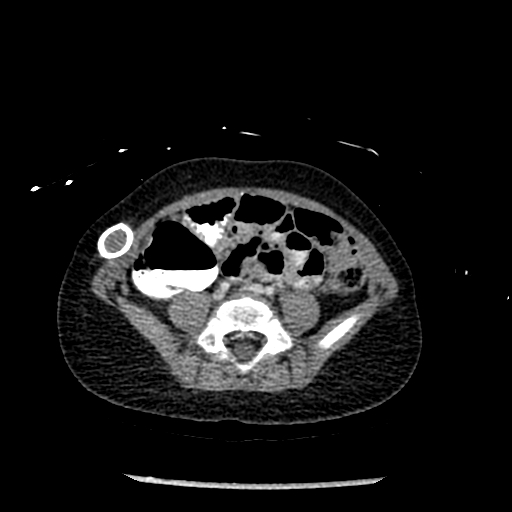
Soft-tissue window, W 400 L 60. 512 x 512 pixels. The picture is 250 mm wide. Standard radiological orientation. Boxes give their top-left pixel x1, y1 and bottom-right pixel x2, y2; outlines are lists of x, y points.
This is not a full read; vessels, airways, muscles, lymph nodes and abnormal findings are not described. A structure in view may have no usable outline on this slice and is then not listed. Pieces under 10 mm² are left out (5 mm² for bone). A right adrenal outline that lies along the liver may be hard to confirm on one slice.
Pediatric CT, axial slice, male, younger than 2 years, IV and oral contrast given.
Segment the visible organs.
Small bowel: outline [240, 191, 258, 192, 335, 217, 359, 246, 365, 263, 346, 262, 333, 267, 314, 291, 277, 283, 241, 283, 223, 276, 204, 289, 182, 291, 165, 299, 146, 296, 136, 289, 130, 277, 131, 263, 151, 222, 193, 204]; area 41.3 cm². The large bowel is at x1=318 y1=264 x2=367 y2=297; area 2.9 cm². Bone at outline [243, 297, 249, 297, 266, 305, 272, 313, 270, 319, 276, 319, 279, 322, 291, 342, 291, 345, 282, 351, 264, 354, 244, 371, 237, 365, 248, 365, 257, 356, 268, 341, 264, 333, 251, 329, 246, 331, 235, 329, 225, 333, 222, 342, 227, 357, 224, 358, 220, 357, 220, 350, 216, 353, 210, 352, 198, 343, 199, 336, 211, 319, 216, 316, 220, 306, 225, 302]; outline [353, 316, 356, 318, 355, 321, 343, 335, 328, 347, 323, 347, 320, 345, 320, 342, 328, 333, 343, 321]. Body surface (skin) at outline [204, 157, 291, 160, 309, 164, 341, 181, 375, 213, 407, 262, 421, 325, 417, 364, 397, 393, 371, 409, 330, 421, 301, 425, 251, 425, 231, 421, 190, 421, 127, 409, 96, 396, 77, 380, 64, 359, 57, 327, 59, 289, 76, 244, 95, 220, 144, 180, 176, 162].